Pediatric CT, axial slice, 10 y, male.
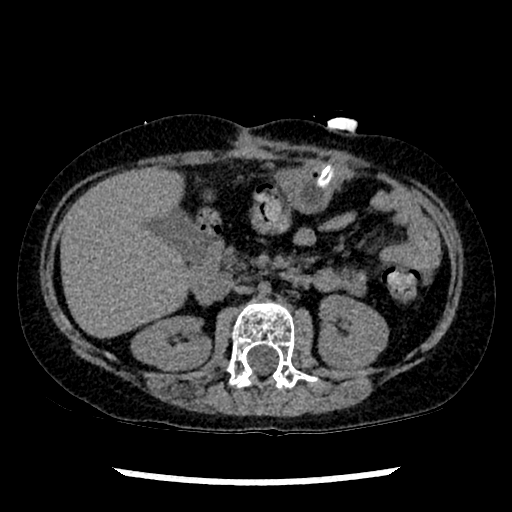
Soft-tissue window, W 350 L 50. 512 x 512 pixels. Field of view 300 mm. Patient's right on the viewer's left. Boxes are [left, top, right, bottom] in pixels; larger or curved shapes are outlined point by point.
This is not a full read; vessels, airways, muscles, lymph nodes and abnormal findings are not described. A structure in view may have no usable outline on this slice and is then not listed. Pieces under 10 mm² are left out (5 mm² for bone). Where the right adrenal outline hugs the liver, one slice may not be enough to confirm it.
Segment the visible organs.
| Organ or tissue | Where |
|---|---|
| Liver | outline 145,169 166,169 183,176 179,202 174,207 147,215 139,226 185,264 186,296 179,307 168,313 123,333 98,337 77,323 66,300 61,269 62,230 74,206 95,187 116,176 |
| Right kidney | outline 179,315 190,315 196,318 200,330 209,337 211,348 203,362 191,368 174,371 145,363 134,355 130,348 130,342 140,330 155,322 |
| Gallbladder | outline 173,209 179,209 186,213 203,235 205,241 204,249 194,260 189,261 182,258 165,243 142,228 142,222 147,217 |
| Duodenum | [189, 239, 232, 305]; [278, 268, 312, 285] |
| Large intestine | [195, 186, 222, 241]; [235, 176, 243, 182]; [251, 182, 293, 235]; [380, 266, 422, 306] |
| Pancreas | [221, 246, 267, 281] |
| Spinal canal | [246, 345, 279, 373] |
| Stomach | outline 313,161 342,164 346,169 346,176 342,184 330,194 329,201 324,209 316,213 306,213 287,200 272,177 278,171 297,168 |
| Small intestine | [292, 226, 316, 245]; [313, 262, 368, 298]; outline 349,210 355,210 358,214 355,220 348,226 337,231 321,231 316,228 318,225 326,220; outline 395,186 405,188 414,196 423,213 433,222 437,230 440,261 429,284 423,283 422,272 414,266 388,264 376,272 374,270 380,262 379,257 376,254 369,255 365,251 366,247 377,238 403,239 406,236 403,227 390,221 394,213 392,210 377,210 370,205 371,198 378,190 383,189 388,192 |
| Left kidney | outline 329,294 340,294 363,302 386,321 389,328 387,344 366,367 339,369 330,366 321,358 317,347 321,323 318,311 322,300 |
| Bones | outline 267,303 284,308 291,317 293,324 291,364 297,371 316,378 314,381 300,377 291,387 284,385 278,387 273,374 279,363 279,354 272,345 263,341 253,345 246,354 246,361 251,370 248,376 249,384 239,387 230,382 232,375 228,368 234,346 232,332 238,317 251,304 |
| Skin surface | outline 187,113 218,116 245,125 302,118 320,122 346,135 371,133 391,136 416,146 447,171 464,194 481,227 495,282 495,312 489,341 474,372 449,401 423,415 344,431 206,433 159,423 118,421 73,396 47,373 32,353 22,331 16,294 20,247 38,200 52,180 91,146 133,126 |